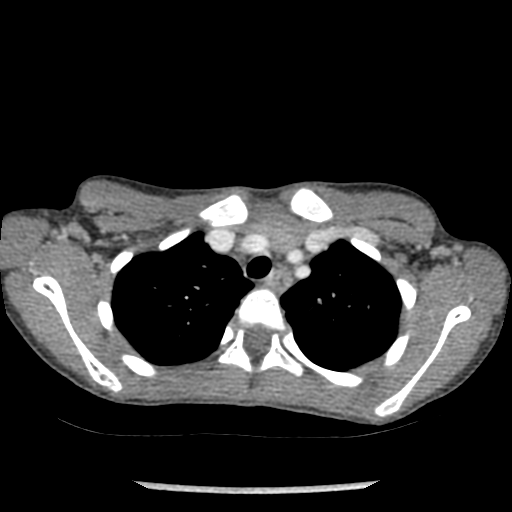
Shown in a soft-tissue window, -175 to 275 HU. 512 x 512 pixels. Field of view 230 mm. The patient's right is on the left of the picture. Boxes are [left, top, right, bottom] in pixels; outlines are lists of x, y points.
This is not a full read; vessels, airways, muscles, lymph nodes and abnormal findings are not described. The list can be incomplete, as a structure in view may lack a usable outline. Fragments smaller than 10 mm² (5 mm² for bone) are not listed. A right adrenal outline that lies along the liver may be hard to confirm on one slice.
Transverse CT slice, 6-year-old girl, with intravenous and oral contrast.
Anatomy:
| Structure | Location |
|---|---|
| Right lung | outline 197,232 213,253 235,261 241,275 252,287 240,297 212,351 193,361 155,363 147,359 116,324 112,309 116,278 134,258 165,252 |
| Spinal canal | [243, 326, 271, 357] |
| Esophagus | [264, 265, 291, 291] |
| Left lung | outline 339,240 370,258 390,276 400,302 395,336 387,348 371,359 342,370 319,365 304,353 281,302 286,292 310,276 312,261 |
| Bones | outline 43,276 49,276 58,283 66,304 69,322 74,332 92,355 117,378 121,385 121,388 117,391 107,385 97,382 92,377 55,306 47,296 40,293 33,287 34,280; [97, 302, 111, 329]; [110, 252, 132, 272]; [123, 355, 152, 376]; [159, 232, 186, 249]; [203, 196, 247, 225]; outline 239,330 242,330 243,332 242,349 249,359 249,369 245,369 233,363 222,363 219,360 220,357 235,341; [222, 326, 233, 343]; [238, 290, 283, 329]; outline 275,334 278,337 281,348 294,361 300,365 302,369 300,375 296,375 278,365 267,367 264,369 262,368 264,357 270,350 272,337; outline 290,332 299,350 313,364 327,370 349,373 358,377 360,380 354,386 337,385 318,371 299,360 285,346 283,342 284,337; [291, 188, 331, 222]; [351, 237, 380, 260]; outline 460,305 466,306 469,309 470,316 466,320 458,322 451,328 440,350 403,399 398,409 382,416 378,415 375,412 375,409 387,399 396,394 425,363 439,339 448,313 452,309; [386, 335, 408, 366]; [397, 280, 416, 308] |
| Skin surface | outline 97,176 118,176 178,188 270,187 302,181 367,181 400,186 423,198 451,232 488,246 510,266 510,303 491,349 465,381 413,413 382,425 363,425 265,407 133,405 110,401 79,387 49,366 24,340 1,303 1,218 22,209 62,205 83,183 |